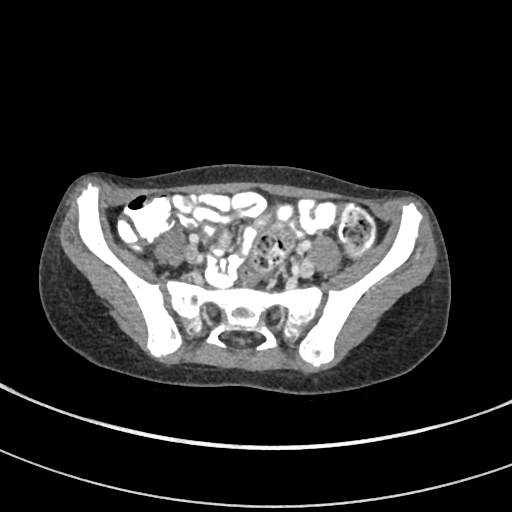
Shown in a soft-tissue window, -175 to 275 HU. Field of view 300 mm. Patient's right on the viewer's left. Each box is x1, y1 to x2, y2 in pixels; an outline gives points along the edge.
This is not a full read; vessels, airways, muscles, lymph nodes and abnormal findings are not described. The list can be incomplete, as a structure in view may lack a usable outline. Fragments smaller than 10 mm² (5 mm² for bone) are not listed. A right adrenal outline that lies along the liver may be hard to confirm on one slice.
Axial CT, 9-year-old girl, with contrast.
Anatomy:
The large intestine is at outline [144, 193, 168, 193, 171, 197, 175, 224, 145, 252, 137, 253, 130, 249, 119, 237, 117, 221, 124, 205, 134, 196]; outline [274, 222, 281, 222, 291, 233, 296, 244, 293, 251, 263, 277, 247, 263, 247, 260, 256, 237]; x1=337 y1=201 x2=377 y2=259. Small intestine: outline [249, 191, 261, 194, 269, 203, 293, 203, 301, 199, 344, 202, 334, 226, 301, 240, 282, 220, 272, 221, 254, 236, 247, 257, 236, 268, 237, 283, 231, 287, 213, 287, 207, 283, 203, 271, 208, 249, 196, 232, 188, 232, 181, 226, 173, 208, 172, 194, 234, 195]. Rectum at x1=238 y1=265 x2=262 y2=286. Bones: outline [90, 185, 97, 189, 99, 224, 107, 246, 128, 269, 144, 281, 157, 286, 161, 293, 163, 306, 173, 320, 181, 339, 179, 346, 170, 353, 156, 356, 150, 351, 148, 329, 135, 296, 125, 280, 98, 257, 80, 235, 78, 199]; outline [169, 282, 184, 282, 206, 290, 247, 288, 269, 294, 316, 288, 321, 293, 321, 298, 313, 316, 293, 326, 295, 333, 286, 332, 288, 309, 283, 305, 274, 304, 261, 312, 255, 328, 234, 326, 220, 332, 217, 337, 222, 345, 219, 346, 210, 343, 208, 338, 215, 328, 228, 324, 224, 309, 212, 301, 204, 302, 199, 307, 197, 317, 200, 324, 197, 329, 192, 319, 181, 315, 173, 307, 167, 287]; x1=259 y1=327 x2=275 y2=349; outline [410, 204, 421, 215, 410, 254, 399, 266, 370, 286, 357, 300, 335, 338, 332, 358, 319, 365, 306, 361, 300, 354, 300, 345, 321, 318, 330, 292, 353, 285, 385, 257, 398, 233, 402, 209]. Skin surface: outline [217, 164, 303, 168, 364, 186, 402, 190, 420, 197, 437, 220, 449, 264, 449, 316, 438, 345, 415, 367, 389, 381, 354, 391, 307, 396, 237, 385, 179, 387, 152, 383, 98, 367, 71, 350, 49, 324, 38, 288, 44, 241, 67, 189, 78, 178, 94, 172, 141, 177].